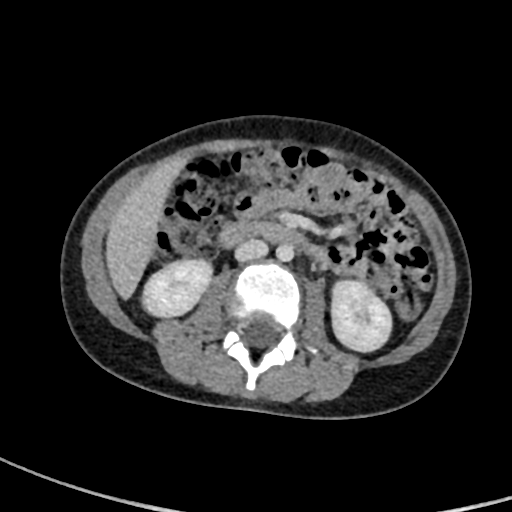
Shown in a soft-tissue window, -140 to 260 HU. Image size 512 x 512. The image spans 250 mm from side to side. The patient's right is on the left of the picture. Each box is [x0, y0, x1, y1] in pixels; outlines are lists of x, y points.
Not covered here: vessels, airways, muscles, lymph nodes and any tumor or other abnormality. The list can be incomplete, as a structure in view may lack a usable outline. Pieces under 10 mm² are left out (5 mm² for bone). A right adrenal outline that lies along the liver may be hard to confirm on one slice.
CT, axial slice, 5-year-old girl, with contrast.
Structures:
Liver at outline 179,157 184,157 185,162 167,190 149,253 137,283 132,293 124,299 116,291 108,270 106,246 110,226 118,209 136,185 160,165. Duodenum: outline 258,221 272,222 298,232 303,235 307,241 305,243 295,243 288,241 271,242 258,236 252,236 230,248 226,248 220,243 220,234 229,224 235,222. Small bowel: outline 333,163 360,168 399,191 429,255 433,274 429,291 407,289 399,297 389,298 359,277 342,277 323,261 307,254 304,248 308,243 353,244 363,227 368,201 365,198 352,211 332,217 277,208 258,219 246,220 233,210 233,200 242,190 251,187 268,190 287,188 300,181 302,170. The large bowel is at outline 288,144 303,149 318,148 329,155 330,161 319,167 300,169 299,180 282,187 255,186 246,175 232,176 216,183 218,210 224,215 220,225 209,229 218,248 216,257 192,256 166,264 154,260 152,247 160,217 164,207 173,201 174,186 188,162 208,157 224,158 236,150 278,148; outline 407,291 416,292 421,300 422,305 419,314 416,318 411,321 404,321 400,319 394,307 394,302 396,300 401,299. Right kidney at outline 189,259 205,260 212,266 211,277 198,300 188,311 180,315 161,317 150,313 142,304 142,292 148,279 169,264. Left kidney at outline 340,280 354,280 362,283 388,308 391,317 391,331 385,342 378,348 358,351 346,346 336,337 332,327 331,306 334,285. Bone: outline 229,332 234,332 237,334 238,341 242,343 248,352 250,364 255,368 261,363 264,356 275,348 289,332 291,333 295,343 292,357 281,365 272,365 264,371 260,372 255,379 254,388 251,390 248,389 246,387 248,381 248,372 233,356 228,354 227,352 229,349 224,347 225,338; outline 269,264 275,264 288,272 297,285 299,294 298,313 289,328 277,321 271,313 263,310 255,309 242,316 237,313 244,305 236,291 240,274 248,266. Body surface (skin): outline 247,114 314,118 356,130 411,165 437,192 453,216 465,244 471,274 467,325 459,349 445,374 414,402 388,413 353,419 305,419 198,405 147,391 116,377 91,359 74,337 62,304 60,258 68,226 85,196 108,171 148,144 197,124.